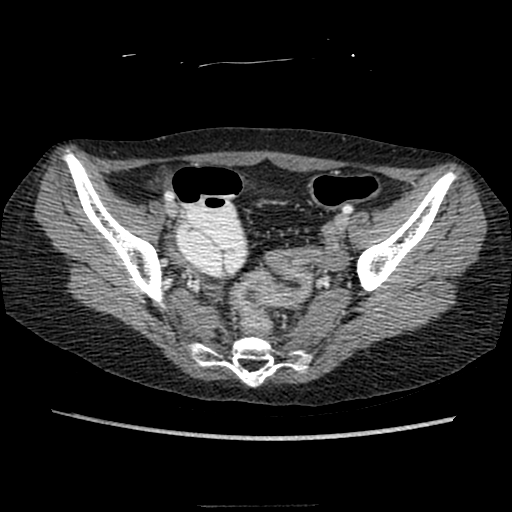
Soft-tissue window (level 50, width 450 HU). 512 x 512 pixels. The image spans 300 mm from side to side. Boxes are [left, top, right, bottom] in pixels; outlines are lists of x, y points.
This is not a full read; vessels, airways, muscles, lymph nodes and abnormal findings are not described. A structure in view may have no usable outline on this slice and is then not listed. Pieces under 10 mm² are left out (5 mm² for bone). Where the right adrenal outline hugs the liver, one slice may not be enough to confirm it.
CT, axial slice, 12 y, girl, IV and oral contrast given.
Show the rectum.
Outline 247,308 258,308 264,310 269,315 273,324 273,328 268,335 251,336 245,334 241,330 239,324 240,314 244,309.
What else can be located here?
Small intestine: outline 186,164 230,167 243,177 243,189 231,202 243,229 248,256 243,267 228,277 203,276 187,266 174,250 173,227 178,213 176,196 159,185 158,175 168,168
Large intestine: outline 329,221 338,229 345,230 345,246 349,257 349,265 345,269 310,269 313,275 311,292 296,307 278,306 270,309 267,315 255,312 239,315 232,309 229,293 233,284 257,266 264,267 281,282 290,283 290,279 275,274 267,267 264,263 265,254 279,248 322,246 321,229; outline 321,173 335,175 371,174 379,180 380,187 378,192 369,199 358,202 347,202 337,208 330,209 317,204 312,199 309,192 310,180
Bones: outline 68,155 73,156 81,164 107,212 122,227 148,242 155,250 161,274 158,298 150,296 133,283 116,250 89,220 80,202 66,161; outline 244,338 261,339 270,345 273,350 281,346 303,350 312,357 308,365 309,368 304,371 298,369 290,371 283,364 279,364 261,382 251,385 241,379 227,361 221,361 215,368 206,367 197,364 190,354 192,344 200,344 210,349 232,347 with a hole 254,357 260,358 265,364 260,372 243,372 239,369 238,363 241,359; outline 446,174 451,174 453,179 427,231 384,281 374,289 366,289 358,274 360,256 371,246 395,233 415,211 434,184
Skin surface: outline 222,126 339,132 404,147 444,152 466,162 510,213 510,299 491,348 462,369 415,389 322,407 283,407 233,400 203,401 129,381 45,341 9,313 1,300 1,211 24,177 49,149 76,138 141,141